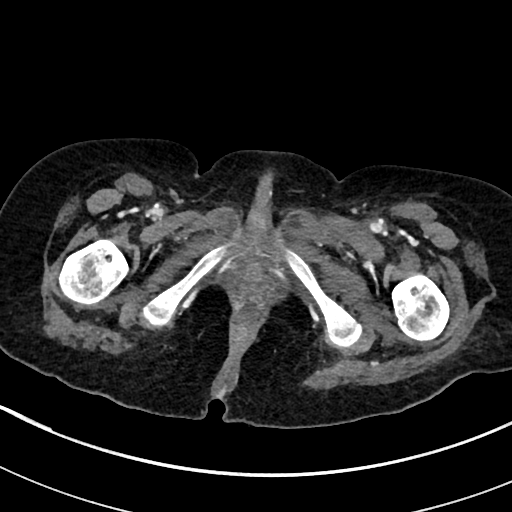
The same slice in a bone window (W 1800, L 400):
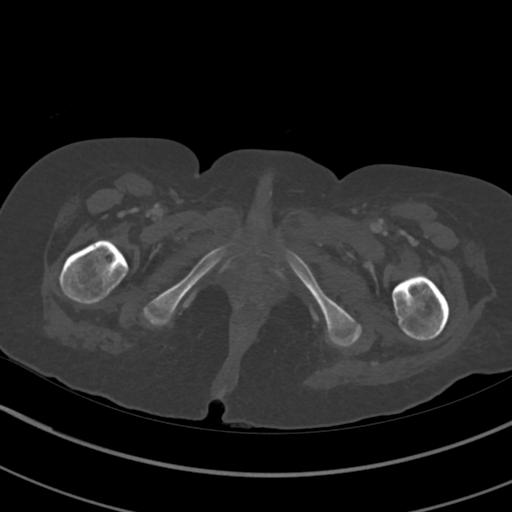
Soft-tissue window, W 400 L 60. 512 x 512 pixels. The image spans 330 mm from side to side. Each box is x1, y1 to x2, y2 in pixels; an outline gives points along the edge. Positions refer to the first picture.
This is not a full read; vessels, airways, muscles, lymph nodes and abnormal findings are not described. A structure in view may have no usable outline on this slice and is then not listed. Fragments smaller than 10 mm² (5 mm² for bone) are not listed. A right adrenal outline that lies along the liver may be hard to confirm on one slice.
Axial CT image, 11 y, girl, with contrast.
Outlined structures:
Right proximal femur: outline [101, 239, 111, 242, 117, 247, 127, 262, 128, 271, 107, 296, 94, 303, 80, 303, 64, 293, 59, 279, 60, 272, 68, 255]; 13.3 cm²
Rectum: outline [239, 325, 247, 326, 249, 331, 248, 336, 245, 340, 240, 343, 236, 343, 233, 339, 232, 334, 234, 328]; 1.1 cm²
Left proximal femur: outline [415, 276, 428, 278, 442, 293, 448, 304, 448, 316, 443, 329, 436, 337, 428, 340, 414, 339, 401, 330, 392, 300, 392, 291, 396, 285]; 11.8 cm²
Other bones: outline [221, 247, 223, 251, 221, 258, 184, 294, 168, 320, 161, 324, 151, 323, 144, 315, 143, 309, 161, 293, 181, 281, 205, 255, 212, 250]; outline [289, 251, 298, 256, 308, 267, 322, 292, 350, 315, 356, 324, 359, 324, 361, 332, 354, 342, 347, 346, 343, 346, 338, 345, 330, 339, 324, 314, 319, 304, 285, 258]
Skin surface: outline [103, 138, 169, 140, 188, 149, 205, 166, 240, 150, 275, 150, 299, 154, 342, 176, 368, 166, 392, 164, 469, 176, 509, 192, 510, 371, 468, 375, 424, 403, 392, 415, 327, 427, 270, 429, 233, 426, 215, 406, 197, 419, 152, 415, 79, 391, 16, 363, 0, 349, 1, 202, 24, 174, 46, 155, 69, 144]